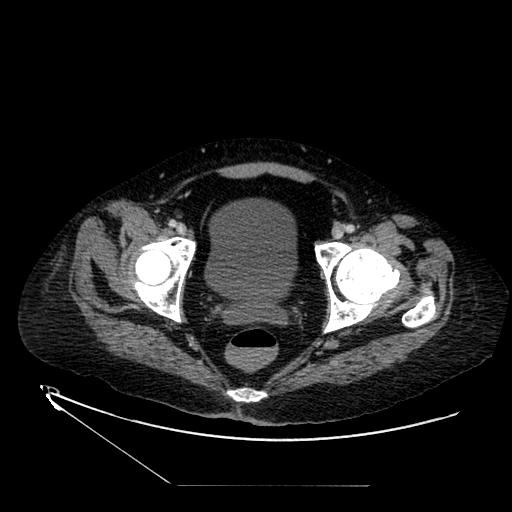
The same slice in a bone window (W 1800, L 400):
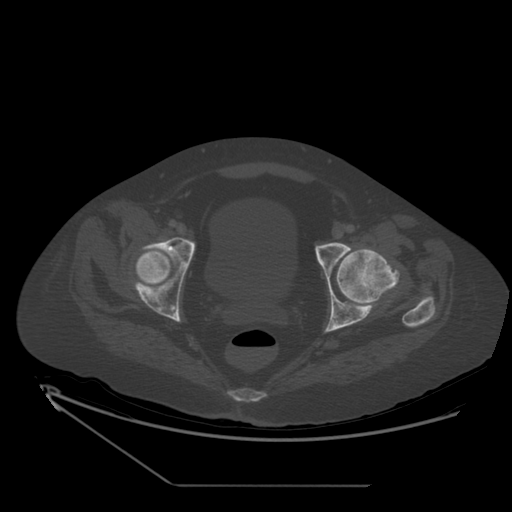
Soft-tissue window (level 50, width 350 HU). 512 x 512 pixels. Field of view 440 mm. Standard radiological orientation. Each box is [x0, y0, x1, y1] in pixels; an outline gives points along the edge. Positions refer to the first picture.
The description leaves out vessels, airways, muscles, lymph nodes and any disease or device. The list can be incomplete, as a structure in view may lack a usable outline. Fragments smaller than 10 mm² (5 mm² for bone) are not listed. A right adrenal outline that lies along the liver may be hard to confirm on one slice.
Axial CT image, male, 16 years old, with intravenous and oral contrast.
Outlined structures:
[{"structure": "rectum", "location": ["[225, 326, 278, 372]"]},
{"structure": "head of the right femur", "location": ["[137, 250, 169, 283]"]},
{"structure": "head of the left femur", "location": ["[336, 249, 398, 302]", "[401, 296, 434, 327]"]},
{"structure": "remaining bones", "location": ["outline 173,237 182,237 191,240 195,244 194,253 181,285 179,298 180,321 178,322 156,312 146,305 138,295 131,281 139,282 145,286 158,282 163,285 174,275 177,268 174,266 174,262 167,252 157,250 154,247 151,249 144,249 142,247 152,242 161,242", "[227, 388, 266, 401]", "outline 329,242 341,242 352,249 332,268 330,282 336,297 340,301 347,297 355,302 374,302 376,305 362,320 325,332 324,329 329,321 330,300 325,276 316,258 315,247 316,245"]},
{"structure": "body surface (skin)", "location": ["outline 232,138 275,138 323,150 363,172 479,251 507,288 503,319 489,356 479,365 382,411 345,421 275,429 191,415 126,395 99,379 54,367 34,356 18,332 18,303 30,271 59,230 87,203 117,184 188,148"]}]